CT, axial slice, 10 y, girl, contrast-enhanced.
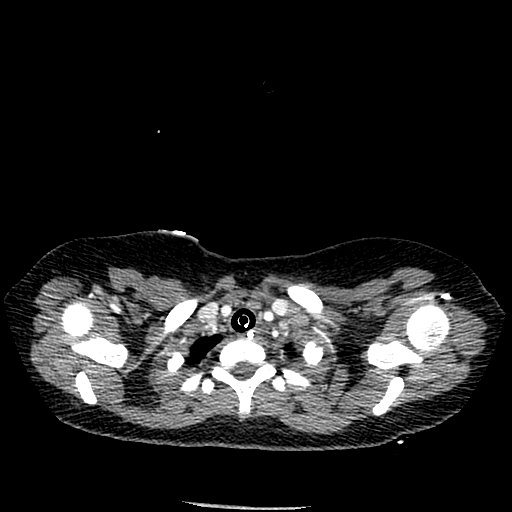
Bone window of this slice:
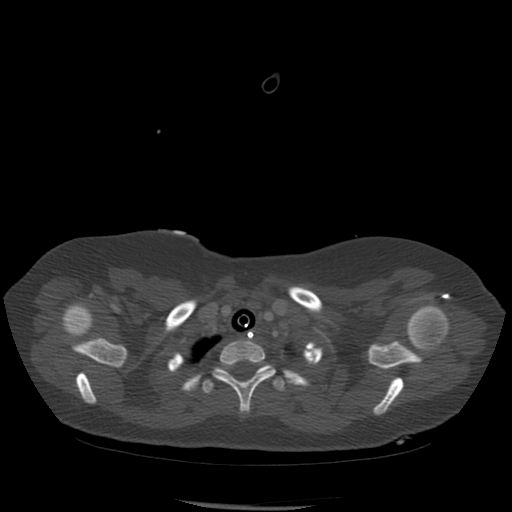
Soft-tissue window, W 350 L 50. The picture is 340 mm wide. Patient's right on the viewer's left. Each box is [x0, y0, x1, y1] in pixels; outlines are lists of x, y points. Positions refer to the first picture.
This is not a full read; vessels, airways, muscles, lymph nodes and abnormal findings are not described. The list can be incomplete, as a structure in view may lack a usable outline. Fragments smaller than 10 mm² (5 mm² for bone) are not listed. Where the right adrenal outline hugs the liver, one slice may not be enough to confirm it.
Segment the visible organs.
| Organ or tissue | Where |
|---|---|
| Spinal canal | [232, 361, 254, 378] |
| Right lung | outline 212,336 218,336 220,338 198,361 192,362 190,360 192,346 199,339 204,337 209,338; 1.9 cm² |
| Esophagus | [241, 330, 261, 340] |
| Bones | [62, 304, 92, 335]; [72, 338, 127, 367]; outline 80,372 83,372 90,382 92,391 96,399 94,403 88,403 85,401 75,385 75,378; outline 188,300 195,301 195,307 191,314 173,330 167,331 165,328 165,321 168,314 175,306; [167, 352, 183, 372]; [182, 374, 200, 391]; [202, 380, 213, 393]; outline 237,340 250,340 258,344 265,354 262,361 275,369 274,374 270,378 265,379 256,386 251,397 250,409 246,413 239,412 239,399 235,390 229,384 215,378 212,374 215,367 222,366 220,354 223,348 229,343 with a hole 242,359 263,364 256,370 254,375 246,381 238,381 226,371 230,366; [272, 377, 284, 390]; [284, 370, 307, 386]; [289, 286, 321, 313]; [304, 342, 322, 364]; [367, 340, 421, 369]; outline 395,377 399,377 402,379 404,384 402,390 383,413 374,413 374,406 378,404 385,395 390,381; [407, 305, 448, 350] |
| Skin surface | outline 149,230 183,232 218,254 236,258 302,254 366,237 419,242 457,258 475,273 497,301 502,313 501,325 483,372 452,416 433,427 376,447 266,451 154,445 95,435 62,421 39,391 16,344 6,311 6,295 39,259 65,242 |